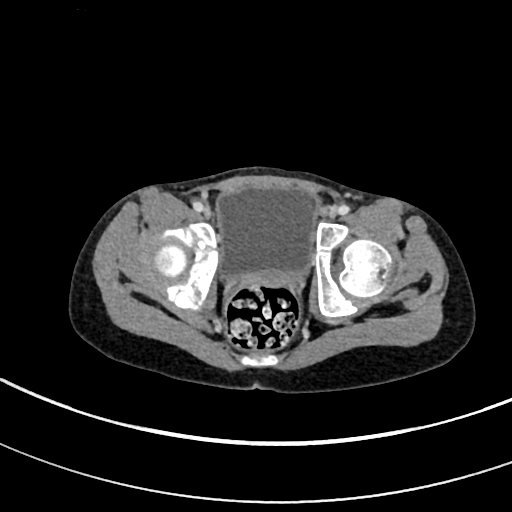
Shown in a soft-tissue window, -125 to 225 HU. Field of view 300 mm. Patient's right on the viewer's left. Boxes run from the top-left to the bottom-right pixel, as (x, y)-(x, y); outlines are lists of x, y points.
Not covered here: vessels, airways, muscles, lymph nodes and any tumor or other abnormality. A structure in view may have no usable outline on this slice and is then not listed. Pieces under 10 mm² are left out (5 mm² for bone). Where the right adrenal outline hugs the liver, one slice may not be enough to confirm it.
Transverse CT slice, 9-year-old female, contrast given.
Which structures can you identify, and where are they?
The bladder is at outline (272, 185) (305, 188) (319, 197) (320, 208) (308, 271) (303, 275) (269, 272) (223, 279) (216, 209) (218, 194) (245, 186); area 29.2 cm². The rectum is at outline (251, 283) (288, 284) (299, 297) (299, 326) (291, 341) (280, 349) (247, 352) (234, 348) (227, 340) (224, 330) (224, 304) (233, 292); area 16.0 cm². Uterus with cervix: (250, 275)-(290, 281). Head of the right femur at (154, 244)-(186, 276); area 3.0 cm². The head of the left femur is at (339, 239)-(391, 297); area 8.4 cm². Remaining bones at (166, 229)-(191, 244); outline (193, 224) (206, 224) (212, 229) (215, 237) (217, 264) (207, 292) (201, 302) (196, 307) (180, 307) (170, 299) (168, 290) (173, 286) (184, 285) (190, 278) (190, 272) (196, 262) (196, 254) (199, 249) (198, 243) (200, 240) (198, 235) (191, 229); (244, 358)-(256, 364); (262, 357)-(275, 364); outline (322, 223) (338, 224) (344, 226) (347, 230) (343, 239) (334, 245) (328, 253) (330, 276) (340, 293) (355, 307) (355, 311) (348, 315) (330, 316) (325, 315) (320, 310) (318, 302) (318, 271) (316, 266) (316, 256) (318, 253) (316, 237) (318, 227). The body surface (skin) is at outline (250, 166) (310, 172) (358, 190) (397, 198) (431, 216) (455, 246) (471, 286) (475, 322) (465, 345) (445, 364) (407, 379) (348, 391) (296, 394) (235, 391) (185, 383) (118, 363) (90, 346) (72, 325) (68, 297) (80, 250) (101, 216) (122, 197) (144, 186).